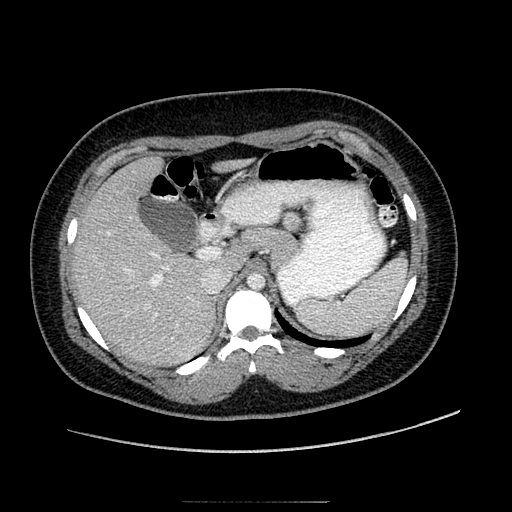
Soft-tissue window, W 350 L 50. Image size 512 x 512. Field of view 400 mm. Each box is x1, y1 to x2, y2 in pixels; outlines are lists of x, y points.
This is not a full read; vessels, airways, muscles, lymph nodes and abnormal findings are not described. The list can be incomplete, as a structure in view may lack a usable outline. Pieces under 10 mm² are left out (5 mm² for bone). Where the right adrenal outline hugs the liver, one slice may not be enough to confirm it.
Axial CT, female, 16 years old, IV and oral contrast given.
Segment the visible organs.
| Organ or tissue | Where |
|---|---|
| Liver | outline [147, 156, 161, 158, 163, 165, 151, 182, 147, 195, 136, 201, 134, 218, 170, 258, 190, 256, 215, 261, 223, 256, 234, 237, 249, 253, 215, 296, 213, 328, 204, 348, 191, 359, 169, 366, 143, 365, 119, 352, 86, 309, 74, 271, 75, 243, 91, 197, 120, 168]; x1=212 y1=158 x2=253 y2=173; about 121.2 cm² on this slice |
| Gallbladder | outline [145, 197, 183, 204, 194, 211, 197, 218, 197, 228, 195, 244, 191, 250, 180, 256, 168, 255, 163, 246, 136, 219, 136, 206]; about 15.9 cm² on this slice |
| Large intestine | x1=150 y1=155 x2=204 y2=200; outline [366, 168, 372, 169, 385, 177, 391, 186, 395, 196, 395, 203, 398, 211, 397, 223, 393, 227, 385, 228, 379, 220, 379, 208, 372, 197, 370, 183, 364, 171]; about 17.9 cm² on this slice |
| Duodenum | x1=197 y1=213 x2=231 y2=243; about 4.4 cm² on this slice |
| Stomach | outline [314, 141, 333, 144, 361, 172, 375, 217, 387, 242, 387, 251, 373, 272, 343, 293, 330, 298, 307, 298, 291, 306, 281, 295, 276, 275, 300, 248, 308, 207, 303, 204, 286, 207, 274, 223, 257, 227, 228, 222, 220, 208, 226, 195, 254, 174, 265, 155]; about 95.5 cm² on this slice |
| Pancreas | x1=240 y1=228 x2=297 y2=267; about 8.6 cm² on this slice |
| Spinal canal | x1=241 y1=326 x2=259 y2=340 |
| Left lung | outline [280, 319, 283, 319, 292, 328, 304, 336, 314, 340, 321, 341, 323, 343, 355, 339, 358, 339, 359, 341, 353, 345, 348, 345, 345, 347, 331, 347, 326, 344, 313, 345, 301, 339, 297, 339, 286, 332, 280, 323]; about 3.2 cm² on this slice |
| Small intestine | x1=281 y1=211 x2=301 y2=233; about 2.2 cm² on this slice |
| Spleen | outline [400, 253, 407, 260, 403, 288, 388, 314, 370, 330, 356, 335, 325, 335, 308, 329, 298, 320, 296, 308, 301, 303, 307, 300, 341, 302, 351, 291]; about 27.5 cm² on this slice |
| Skeleton | x1=67 y1=220 x2=77 y2=242; outline [79, 308, 81, 308, 88, 315, 99, 332, 107, 348, 99, 344, 90, 335, 82, 323, 78, 312]; outline [200, 357, 206, 358, 207, 360, 199, 369, 188, 374, 181, 374, 177, 371, 182, 366]; outline [267, 335, 271, 335, 274, 339, 279, 341, 282, 352, 280, 352, 276, 347, 272, 345, 263, 344, 253, 353, 247, 351, 242, 347, 231, 351, 224, 359, 221, 358, 220, 354, 219, 357, 218, 356, 218, 353, 230, 341, 232, 336, 252, 342, 258, 337]; x1=225 y1=290 x2=271 y2=334; x1=249 y1=362 x2=255 y2=372; x1=315 y1=348 x2=343 y2=358; outline [412, 278, 415, 278, 413, 293, 403, 310, 394, 318, 403, 291, 408, 282]; outline [405, 194, 411, 200, 415, 209, 415, 219, 412, 219, 407, 212, 403, 200] |
| Outer skin contour | outline [250, 88, 310, 88, 361, 100, 388, 116, 431, 163, 449, 199, 457, 237, 455, 288, 447, 318, 434, 346, 413, 372, 383, 391, 337, 407, 275, 419, 185, 419, 141, 409, 82, 387, 60, 368, 50, 353, 38, 326, 32, 300, 30, 239, 38, 204, 48, 182, 64, 157, 91, 128, 121, 110, 172, 96, 226, 93] |